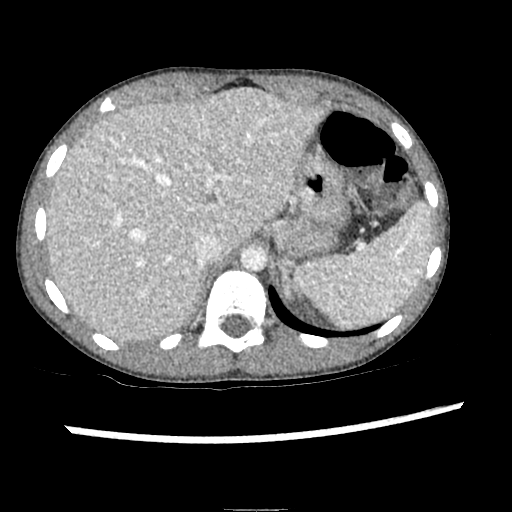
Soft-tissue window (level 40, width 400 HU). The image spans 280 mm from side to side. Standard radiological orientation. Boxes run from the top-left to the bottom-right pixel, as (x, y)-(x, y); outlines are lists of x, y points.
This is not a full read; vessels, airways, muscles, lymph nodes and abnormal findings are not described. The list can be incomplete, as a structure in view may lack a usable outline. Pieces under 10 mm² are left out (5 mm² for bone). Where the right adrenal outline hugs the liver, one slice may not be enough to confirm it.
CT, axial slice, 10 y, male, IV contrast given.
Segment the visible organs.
| Label | Position |
|---|---|
| Spinal canal | (221, 314)-(250, 337) |
| Left lung | outline (271, 287) (275, 291) (277, 297) (281, 301) (283, 306) (291, 315) (305, 324) (314, 326) (316, 328) (320, 328) (322, 330) (331, 331) (334, 334) (331, 336) (315, 335) (313, 333) (305, 333) (299, 329) (295, 329) (287, 325) (276, 314) (272, 306) (272, 302) (270, 300) (269, 295) (269, 289); about 2.2 cm² on this slice |
| Liver | outline (236, 88) (261, 90) (285, 101) (328, 109) (309, 137) (286, 202) (270, 221) (235, 245) (228, 245) (215, 233) (200, 235) (195, 240) (193, 250) (205, 260) (206, 272) (197, 305) (181, 326) (132, 341) (117, 340) (96, 331) (70, 307) (56, 283) (50, 264) (47, 215) (62, 164) (94, 125) (116, 112) (137, 106) (196, 101); about 134.1 cm² on this slice |
| Spleen | outline (418, 200) (424, 201) (429, 208) (432, 238) (425, 269) (410, 295) (394, 312) (374, 323) (343, 328) (331, 322) (294, 281) (295, 270) (309, 260) (362, 251) (391, 228); about 28.7 cm² on this slice |
| Stomach | outline (306, 153) (324, 160) (334, 169) (345, 190) (349, 213) (332, 246) (315, 253) (292, 256) (288, 253) (288, 244) (294, 231) (290, 222) (289, 201) (300, 163); about 14.0 cm² on this slice |
| Pancreas | (269, 224)-(291, 248); about 1.2 cm² on this slice |
| Large intestine | outline (332, 108) (364, 116) (390, 134) (407, 163) (416, 187) (416, 196) (408, 206) (394, 210) (375, 209) (365, 190) (329, 161) (317, 139) (317, 130); about 18.4 cm² on this slice |
| Left adrenal gland | outline (278, 265) (291, 270) (289, 277) (304, 294) (305, 298) (303, 300) (299, 300) (296, 293) (291, 289) (289, 290) (296, 299) (288, 300) (284, 296) (282, 279) (278, 269); about 1.4 cm² on this slice |
| Skeleton | (35, 208)-(46, 239); outline (47, 279) (52, 281) (61, 293) (67, 307) (66, 312) (62, 311) (48, 295) (45, 288) (45, 281); outline (62, 145) (65, 145) (66, 147) (66, 155) (55, 173) (51, 176) (48, 176) (46, 174) (46, 168) (50, 156) (56, 149); (93, 333)-(118, 350); (100, 98)-(114, 112); (160, 333)-(181, 349); outline (229, 271) (252, 275) (261, 285) (265, 297) (263, 320) (259, 325) (263, 341) (240, 351) (234, 351) (223, 344) (199, 345) (205, 328) (206, 308) (213, 285) (222, 274) with a hole (232, 312) (244, 314) (252, 325) (252, 328) (240, 338) (232, 338) (218, 327) (221, 321) (218, 318); (300, 334)-(327, 348); (377, 315)-(401, 337); (392, 123)-(412, 148); (425, 182)-(438, 207); (426, 247)-(441, 277) |
| Outer skin contour | outline (178, 66) (298, 68) (341, 76) (384, 99) (421, 139) (439, 170) (447, 195) (447, 258) (437, 291) (423, 315) (381, 355) (355, 369) (304, 379) (162, 383) (131, 377) (94, 360) (63, 338) (34, 309) (18, 273) (16, 235) (26, 185) (39, 156) (64, 123) (95, 95) (133, 76) |